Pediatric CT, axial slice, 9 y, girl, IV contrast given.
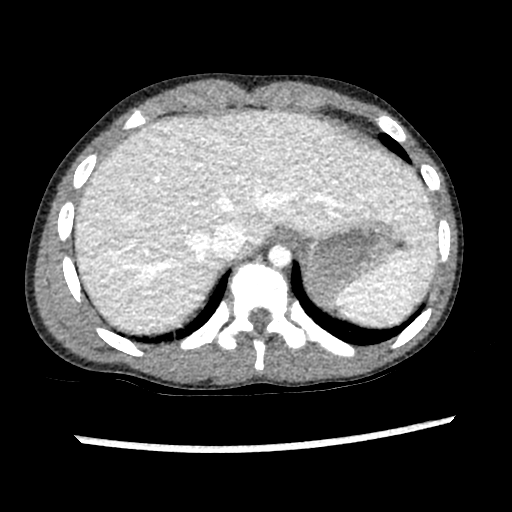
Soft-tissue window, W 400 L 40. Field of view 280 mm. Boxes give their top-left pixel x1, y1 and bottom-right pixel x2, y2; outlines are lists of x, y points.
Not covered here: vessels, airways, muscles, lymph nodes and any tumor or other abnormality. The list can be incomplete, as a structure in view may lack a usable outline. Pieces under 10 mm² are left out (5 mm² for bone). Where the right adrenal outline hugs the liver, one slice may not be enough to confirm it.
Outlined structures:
| Organ or tissue | Where |
|---|---|
| Spinal canal | outline [254, 307, 266, 307, 269, 308, 272, 312, 272, 320, 262, 329, 258, 329, 254, 326, 248, 318, 250, 310] |
| Right lung | outline [222, 280, 225, 281, 225, 286, 221, 298, 213, 312, 199, 326, 192, 328, 191, 325, 204, 311] |
| Left lung | outline [294, 268, 296, 268, 297, 270, 301, 292, 307, 301, 316, 310, 325, 315, 330, 320, 327, 321, 324, 325, 318, 322, 312, 315, 309, 315, 306, 312, 304, 306, 294, 292, 292, 286, 292, 274]; outline [338, 322, 342, 322, 354, 328, 360, 328, 362, 330, 370, 331, 398, 329, 396, 333, 390, 337, 380, 341, 376, 341, 374, 343, 355, 343, 353, 341, 347, 341, 333, 333, 332, 327, 336, 329, 338, 327]; x1=381 y1=135 x2=405 y2=158 |
| Esophagus | outline [281, 226, 291, 228, 299, 234, 299, 241, 296, 245, 288, 246, 280, 242, 273, 244, 269, 241, 272, 232, 276, 228] |
| Liver | outline [234, 109, 295, 112, 328, 118, 363, 132, 388, 149, 415, 174, 433, 208, 437, 229, 433, 273, 421, 253, 389, 225, 376, 219, 357, 221, 317, 236, 308, 236, 289, 225, 280, 224, 251, 251, 223, 261, 199, 301, 176, 325, 143, 334, 123, 331, 109, 324, 86, 292, 76, 257, 76, 216, 90, 177, 118, 143, 151, 122, 175, 115] |
| Spleen | outline [400, 248, 416, 251, 429, 266, 430, 282, 416, 307, 397, 324, 381, 328, 365, 326, 341, 315, 334, 304, 336, 293] |
| Stomach | outline [365, 221, 385, 224, 402, 240, 403, 245, 341, 286, 333, 295, 332, 308, 326, 309, 313, 300, 306, 287, 306, 250, 315, 238] |
| Skeleton | outline [66, 203, 70, 203, 73, 206, 73, 222, 69, 234, 63, 239, 60, 237, 58, 233, 58, 216, 60, 210]; outline [65, 258, 68, 258, 73, 264, 79, 281, 78, 299, 74, 297, 71, 293, 64, 277, 62, 263]; outline [92, 155, 95, 157, 95, 164, 93, 169, 86, 180, 80, 186, 77, 187, 74, 184, 74, 173, 77, 167, 87, 157]; outline [100, 328, 112, 332, 130, 341, 137, 348, 140, 354, 131, 355, 113, 347, 102, 339, 98, 334, 97, 331]; x1=126 y1=111 x2=144 y2=127; outline [247, 264, 261, 264, 281, 275, 286, 285, 284, 316, 287, 320, 292, 321, 290, 309, 297, 303, 315, 324, 351, 347, 353, 353, 339, 355, 313, 340, 299, 347, 291, 347, 281, 334, 268, 330, 272, 314, 262, 306, 249, 311, 247, 318, 252, 327, 248, 331, 240, 330, 233, 336, 235, 345, 231, 349, 223, 347, 216, 340, 185, 349, 182, 346, 184, 340, 203, 326, 222, 303, 229, 312, 222, 326, 225, 328, 234, 320, 232, 280, 238, 270]; x1=254 y1=341 x2=264 y2=369; outline [383, 116, 390, 118, 401, 128, 405, 135, 404, 139, 401, 141, 397, 140, 382, 129, 379, 124, 379, 120]; outline [426, 310, 430, 311, 430, 315, 423, 327, 405, 343, 395, 346, 394, 344, 400, 334, 418, 316]; x1=422 y1=165 x2=439 y2=189; outline [442, 221, 445, 221, 449, 227, 449, 252, 445, 259, 442, 258, 440, 253, 438, 241, 438, 229] |
| Outer skin contour | outline [202, 73, 308, 75, 346, 82, 388, 103, 433, 149, 455, 192, 461, 217, 463, 253, 451, 309, 438, 332, 421, 349, 383, 371, 352, 381, 300, 387, 251, 385, 201, 391, 175, 389, 125, 375, 83, 369, 61, 358, 42, 340, 27, 308, 25, 267, 34, 220, 54, 172, 72, 147, 121, 100, 152, 84] |